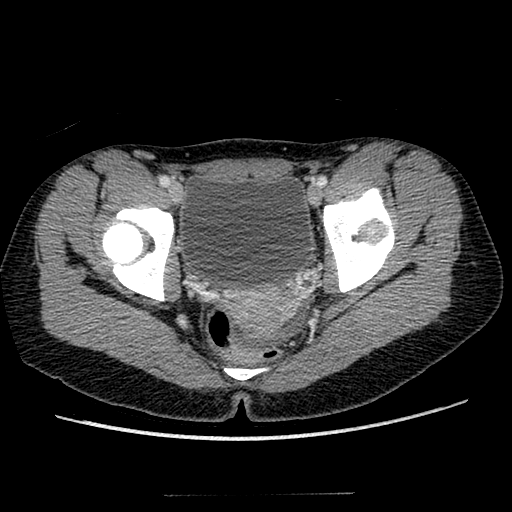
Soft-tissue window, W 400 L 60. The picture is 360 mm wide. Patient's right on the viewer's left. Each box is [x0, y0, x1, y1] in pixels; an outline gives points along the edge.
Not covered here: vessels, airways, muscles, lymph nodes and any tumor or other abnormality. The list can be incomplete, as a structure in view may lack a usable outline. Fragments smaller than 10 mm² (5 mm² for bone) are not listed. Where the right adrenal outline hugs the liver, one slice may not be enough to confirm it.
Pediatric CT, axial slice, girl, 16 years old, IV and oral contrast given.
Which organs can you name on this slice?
Upper right femur, bladder, rectum and uterus with cervix.
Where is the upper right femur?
At [104, 224, 142, 262].
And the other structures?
- Bladder: outline 193,175 226,182 274,180 287,176 297,178 304,188 313,241 313,255 302,275 284,287 261,291 221,289 197,279 184,263 180,246 185,185
- Rectum: outline 218,305 225,308 231,314 242,335 250,343 259,347 278,346 282,349 281,358 268,363 238,364 219,357 213,350 205,334 205,322 208,312 211,308
- Uterus with cervix: outline 306,277 313,280 311,293 282,331 266,343 251,340 244,333 237,318 221,299 225,296 262,296 287,292 294,289
- Remaining bones: outline 141,206 153,207 166,212 173,221 173,233 164,266 163,299 161,300 128,288 113,271 114,266 130,266 137,263 155,249 154,239 145,229 117,221 117,215 122,209; [225, 368, 262, 379]; outline 371,189 377,191 389,216 394,238 393,246 382,266 368,280 352,289 342,291 338,284 334,255 324,227 324,208 331,204 355,200 with a hole 372,217 379,218 390,228 388,234 374,245 354,242 351,236
- Body surface (skin): outline 366,136 415,144 441,156 459,171 475,197 503,276 501,300 485,325 407,383 367,405 315,419 259,423 240,413 222,423 195,423 162,419 103,403 37,371 23,359 1,295 1,257 31,195 62,166 84,154 117,144 187,146 228,138 331,142